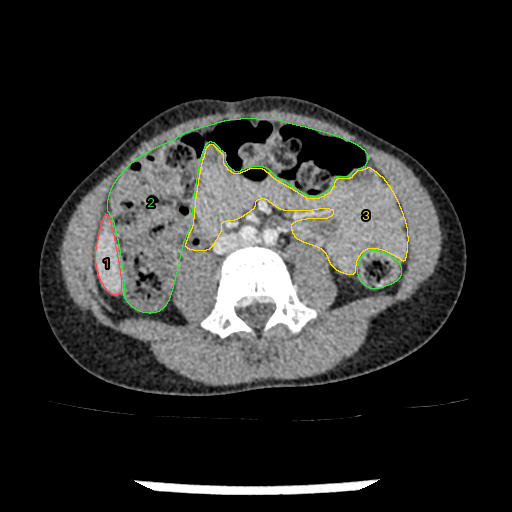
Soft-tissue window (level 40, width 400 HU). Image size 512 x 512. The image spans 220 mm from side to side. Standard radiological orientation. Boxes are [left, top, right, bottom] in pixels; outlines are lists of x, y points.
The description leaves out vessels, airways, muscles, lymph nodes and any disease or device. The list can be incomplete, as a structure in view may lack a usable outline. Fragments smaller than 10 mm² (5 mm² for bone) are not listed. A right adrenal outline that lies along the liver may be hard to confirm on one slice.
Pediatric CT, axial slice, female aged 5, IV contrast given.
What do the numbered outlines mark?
1: liver
2: large bowel
3: small bowel
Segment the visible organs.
- Liver: outline 106,214 111,222 121,275 121,291 116,295 107,291 103,286 98,276 95,264 95,249 98,233 102,219
- Small bowel: outline 209,144 223,154 223,162 232,172 262,168 307,198 323,196 331,190 337,178 349,178 357,170 370,167 390,186 403,213 408,236 405,260 381,249 368,248 358,257 353,274 340,272 330,264 320,248 297,239 291,230 293,222 326,218 333,213 331,209 283,210 263,198 258,199 254,208 243,216 224,221 209,249 187,248 185,243 193,224 200,167
- Large bowel: outline 240,118 278,119 327,132 357,144 365,150 368,159 365,166 348,176 335,177 327,191 311,197 265,167 251,166 234,171 227,165 225,153 213,142 208,142 198,166 191,225 183,242 169,300 156,312 135,309 123,295 120,250 114,223 107,211 107,199 113,183 136,158 180,134; outline 369,250 378,250 396,259 401,266 400,277 393,283 379,288 370,288 364,285 358,277 357,265 360,257
- Bone: outline 247,247 265,248 274,252 285,266 297,298 314,312 298,330 294,331 284,323 268,326 276,308 274,301 268,296 242,298 236,303 234,311 247,326 245,331 221,336 203,325 216,305 227,258 233,252
- Body surface (skin): outline 268,96 295,98 321,106 401,149 435,179 454,208 465,243 463,282 449,316 427,342 402,359 363,375 318,385 184,396 137,391 93,375 62,347 42,304 39,282 42,247 60,207 97,166 161,112 194,100 238,101